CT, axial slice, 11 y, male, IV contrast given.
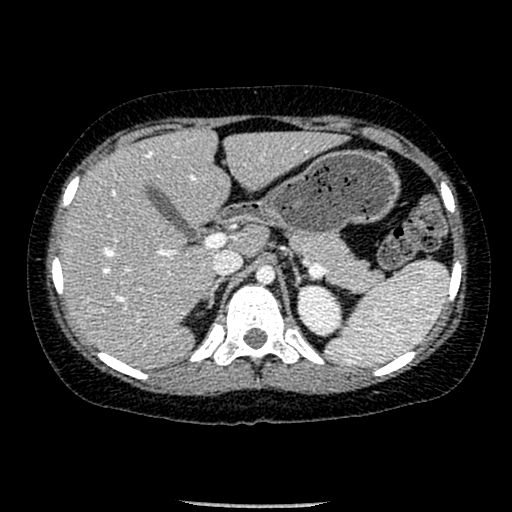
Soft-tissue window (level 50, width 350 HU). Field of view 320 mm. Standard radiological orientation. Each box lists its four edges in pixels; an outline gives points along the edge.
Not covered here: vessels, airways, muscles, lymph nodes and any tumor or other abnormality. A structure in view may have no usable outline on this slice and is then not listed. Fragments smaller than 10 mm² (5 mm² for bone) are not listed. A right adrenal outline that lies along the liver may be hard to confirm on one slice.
Structures:
Liver: outline (188, 129) (209, 129) (215, 133) (217, 144) (212, 161) (227, 175) (229, 188) (215, 213) (195, 227) (160, 187) (148, 179) (139, 184) (146, 204) (155, 215) (178, 235) (206, 249) (213, 261) (211, 281) (181, 321) (194, 337) (190, 351) (174, 363) (147, 369) (99, 350) (81, 332) (66, 296) (61, 261) (62, 232) (70, 205) (82, 181) (95, 165) (142, 140); outline (288, 131) (339, 134) (348, 137) (308, 157) (260, 188) (252, 192) (245, 190) (230, 170) (224, 139) (236, 134); outline (249, 223) (265, 226) (269, 229) (269, 235) (263, 245) (249, 258) (247, 258) (234, 247) (229, 237) (231, 233) (236, 229); about 129.5 cm² on this slice
Gallbladder: outline (144, 182) (149, 182) (156, 186) (180, 210) (191, 227) (193, 232) (193, 235) (191, 237) (186, 237) (180, 234) (158, 215) (143, 191) (142, 184); about 4.5 cm² on this slice
Right adrenal gland: outline (221, 277) (223, 279) (216, 290) (213, 304) (211, 307) (209, 307) (209, 297) (202, 297) (210, 289) (215, 281)
Duodenum: outline (249, 201) (256, 201) (258, 203) (258, 208) (263, 218) (263, 221) (247, 218) (239, 219) (225, 224) (217, 223) (215, 221) (216, 216) (224, 207) (231, 204); about 3.1 cm² on this slice
Spinal canal: outline (251, 330) (259, 330) (265, 334) (265, 340) (259, 346) (251, 346) (246, 341) (245, 334)
Stomach: outline (340, 150) (374, 154) (395, 170) (399, 187) (395, 202) (387, 213) (370, 222) (349, 222) (324, 234) (302, 233) (267, 219) (261, 202) (269, 192) (302, 172) (319, 157); about 32.3 cm² on this slice
Pancreas: outline (287, 234) (309, 237) (336, 235) (356, 257) (381, 272) (385, 278) (364, 293) (342, 289) (325, 278) (325, 271) (320, 265) (302, 260) (289, 242); about 11.8 cm² on this slice
Left adrenal gland: left=292, top=266, right=305, bottom=283
Left kidney: outline (312, 284) (325, 287) (335, 296) (340, 305) (342, 314) (341, 323) (336, 331) (327, 336) (321, 336) (312, 332) (304, 324) (298, 313) (298, 292) (303, 286); about 7.2 cm² on this slice
Spleen: outline (421, 260) (438, 262) (447, 272) (443, 306) (422, 337) (403, 352) (380, 363) (349, 365) (330, 361) (325, 356) (325, 349) (358, 302) (401, 269); about 30.4 cm² on this slice
Large intestine: outline (426, 194) (433, 194) (437, 197) (448, 223) (448, 230) (441, 246) (430, 252) (419, 249) (408, 262) (397, 269) (382, 269) (376, 263) (375, 252) (383, 236) (405, 217); about 12.5 cm² on this slice
Skeleton: outline (56, 259) (60, 264) (63, 279) (63, 287) (61, 292) (57, 290) (52, 277) (52, 265); left=63, top=178, right=78, bottom=204; outline (102, 353) (111, 356) (130, 367) (138, 370) (145, 374) (146, 377) (138, 378) (111, 367) (100, 358) (99, 354); outline (246, 286) (261, 287) (270, 293) (283, 322) (282, 335) (288, 330) (296, 330) (319, 356) (321, 363) (313, 362) (299, 352) (296, 360) (290, 363) (271, 352) (261, 356) (238, 355) (224, 365) (216, 362) (213, 352) (198, 361) (192, 360) (192, 356) (203, 345) (215, 325) (222, 327) (224, 335) (213, 351) (226, 340) (230, 302) (234, 295) with a hole (251, 327) (261, 328) (268, 337) (256, 350) (243, 340) (243, 335); outline (407, 352) (412, 352) (413, 356) (406, 364) (382, 375) (377, 375) (375, 373) (380, 368); left=441, top=183, right=454, bottom=210; outline (456, 263) (459, 264) (461, 269) (460, 280) (455, 295) (452, 298) (450, 298) (449, 283) (452, 276) (454, 265)
Outer skin contour: outline (275, 84) (333, 86) (393, 100) (419, 117) (454, 159) (477, 200) (491, 260) (487, 322) (471, 368) (454, 388) (429, 401) (372, 415) (303, 423) (183, 423) (109, 409) (82, 399) (64, 384) (46, 358) (28, 304) (28, 238) (38, 202) (55, 168) (96, 119) (134, 98) (188, 88)